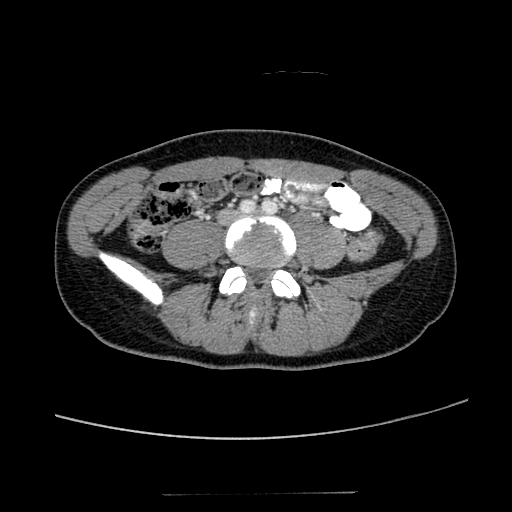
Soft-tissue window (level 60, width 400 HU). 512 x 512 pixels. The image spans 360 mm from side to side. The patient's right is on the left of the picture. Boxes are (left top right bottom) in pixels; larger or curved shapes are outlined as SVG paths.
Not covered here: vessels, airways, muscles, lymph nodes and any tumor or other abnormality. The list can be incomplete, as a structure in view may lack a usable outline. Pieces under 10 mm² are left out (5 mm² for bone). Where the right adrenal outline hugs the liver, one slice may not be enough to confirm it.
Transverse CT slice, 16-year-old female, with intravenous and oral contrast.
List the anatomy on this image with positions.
- Large intestine: outline M148 190H156L167 194H183L191 202L193 208L192 214L172 225L166 231L161 245L156 250L149 252L141 251L134 247L127 234L128 215L139 198Z; outline M372 232H378L381 237L374 254L365 261L357 262L351 260L348 257V246L350 242L357 237Z
- Small intestine: outline M244 169L281 179L317 182L340 180L359 196L371 215L370 223L361 231L340 229L329 223V216L324 210L312 205L293 203L276 193L235 195L230 191L223 199L206 201L199 208L182 190L168 192L156 187L157 183L166 180L213 179Z
- Skeleton: outline M104 254L127 263L136 269L145 278L156 284L161 291V300L158 303H154L133 286L119 277L106 265L102 259L101 257Z; outline M233 267H239L243 272L245 278V286L241 291L238 292L223 293L220 290V283L226 271Z; outline M242 218H250L252 220L250 227L230 247H228L226 245V236L228 230L233 223Z; outline M266 217H271L281 221L293 232L295 237V250L292 253L289 254L284 247L281 233L273 225L268 224L264 221L263 219Z; outline M278 270H283L291 275L299 287V293L297 295L286 297L276 294L272 288V280L274 274Z
- Outer skin contour: outline M234 128L283 130L324 138L402 170L433 192L445 210L453 235L455 284L443 313L417 339L384 357L315 369H214L144 357L113 348L70 314L56 284L54 238L58 214L71 190L95 169L123 156L180 136Z